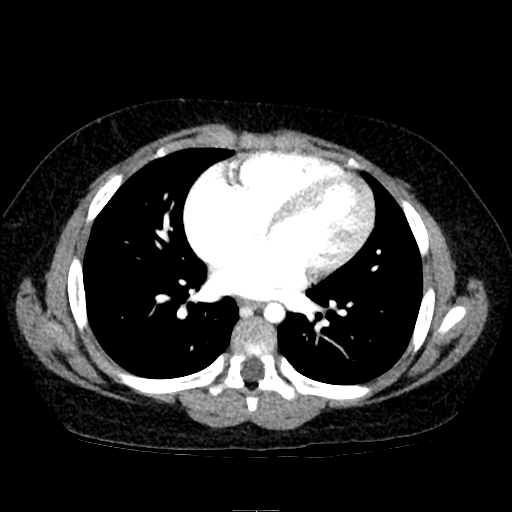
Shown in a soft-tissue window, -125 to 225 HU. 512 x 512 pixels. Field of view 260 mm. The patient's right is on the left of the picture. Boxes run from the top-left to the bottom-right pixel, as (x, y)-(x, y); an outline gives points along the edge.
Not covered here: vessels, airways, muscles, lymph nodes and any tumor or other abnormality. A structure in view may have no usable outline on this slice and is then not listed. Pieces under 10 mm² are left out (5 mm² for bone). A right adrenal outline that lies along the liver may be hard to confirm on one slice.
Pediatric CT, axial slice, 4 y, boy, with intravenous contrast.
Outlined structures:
Spinal canal: (243, 359)-(262, 380)
Right lung: outline (199, 149) (228, 152) (193, 180) (181, 208) (185, 239) (203, 263) (205, 276) (198, 287) (187, 288) (181, 302) (175, 303) (172, 300) (174, 296) (163, 291) (155, 294) (145, 318) (148, 320) (156, 308) (168, 302) (177, 307) (175, 318) (183, 321) (192, 311) (192, 305) (216, 304) (225, 298) (235, 303) (237, 318) (226, 347) (208, 365) (176, 377) (147, 377) (123, 367) (98, 340) (86, 306) (88, 292) (84, 286) (84, 257) (98, 215) (137, 172) (177, 152) with a hole (172, 198) (176, 203) (170, 215) (174, 231) (169, 245) (151, 229) (161, 226) (161, 216)
Left lung: outline (369, 177) (384, 188) (405, 217) (421, 263) (421, 298) (407, 344) (388, 369) (356, 383) (329, 383) (301, 373) (288, 360) (278, 342) (278, 329) (289, 314) (300, 314) (315, 335) (314, 348) (321, 338) (337, 348) (346, 361) (357, 361) (342, 345) (322, 332) (330, 326) (328, 316) (331, 313) (345, 318) (348, 309) (356, 303) (351, 299) (345, 302) (330, 297) (322, 304) (309, 297) (307, 292) (345, 266) (364, 247) (374, 231) (376, 198) (367, 179)
Heart: outline (266, 151) (314, 156) (351, 170) (366, 183) (374, 213) (366, 238) (340, 266) (301, 289) (262, 295) (231, 286) (194, 251) (184, 224) (184, 207) (193, 185) (212, 166) (240, 154)
Esophagus: (237, 298)-(260, 308)
Bones: outline (74, 260) (78, 261) (81, 268) (85, 300) (85, 323) (81, 327) (76, 322) (70, 306) (68, 295) (68, 273) (70, 270) (70, 266); outline (114, 176) (120, 176) (119, 185) (101, 209) (91, 219) (89, 219) (88, 213) (92, 200) (99, 190); outline (220, 356) (223, 357) (222, 368) (209, 383) (174, 392) (144, 392) (126, 383) (121, 376) (122, 374) (137, 378) (154, 380) (180, 378) (205, 369); outline (235, 355) (243, 356) (243, 359) (240, 362) (240, 375) (243, 385) (238, 388) (228, 386) (225, 383) (231, 365) (230, 361); (246, 397)-(256, 411); outline (250, 344) (254, 346) (258, 345) (260, 347) (263, 344) (266, 352) (273, 359) (274, 369) (277, 376) (284, 384) (293, 389) (293, 397) (288, 399) (276, 390) (260, 388) (259, 383) (264, 378) (265, 374) (265, 364) (261, 359) (260, 354) (249, 352) (248, 346); outline (283, 358) (295, 371) (311, 380) (331, 385) (358, 386) (366, 388) (367, 391) (358, 397) (346, 399) (335, 399) (314, 394) (301, 393) (296, 389) (292, 381) (282, 372) (281, 363); outline (404, 202) (407, 202) (415, 210) (423, 222) (428, 234) (428, 245) (423, 253) (420, 250) (406, 217) (403, 205); outline (430, 290) (432, 290) (434, 294) (434, 307) (430, 325) (423, 341) (415, 349) (413, 338) (416, 321) (422, 300); (439, 306)-(465, 331)
Skin surface: outline (180, 97) (293, 103) (379, 118) (425, 138) (460, 170) (510, 240) (510, 300) (478, 380) (447, 421) (418, 435) (374, 443) (279, 451) (179, 451) (97, 441) (74, 432) (58, 417) (22, 358) (1, 300) (1, 215) (42, 159) (77, 129) (134, 104)